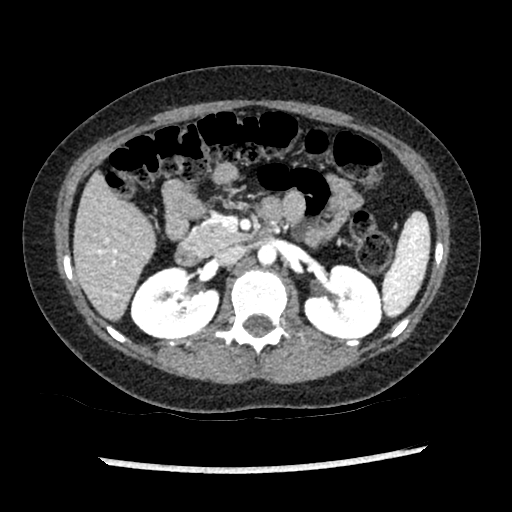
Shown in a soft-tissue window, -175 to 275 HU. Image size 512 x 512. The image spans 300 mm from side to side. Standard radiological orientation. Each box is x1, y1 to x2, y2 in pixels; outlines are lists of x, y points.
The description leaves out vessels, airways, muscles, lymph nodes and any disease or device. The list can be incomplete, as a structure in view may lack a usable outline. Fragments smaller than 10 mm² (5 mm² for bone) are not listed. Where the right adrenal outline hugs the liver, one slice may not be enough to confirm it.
Axial CT image, 9 y, female, IV contrast given.
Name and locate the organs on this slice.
Spinal canal: x1=245 y1=314 x2=270 y2=336
Liver: outline [96, 170, 114, 197, 133, 204, 147, 217, 155, 237, 153, 251, 143, 264, 117, 321, 106, 318, 91, 302, 80, 283, 74, 261, 78, 206]; about 27.0 cm² on this slice
Spleen: outline [414, 212, 422, 213, 427, 220, 429, 231, 427, 265, 421, 283, 411, 301, 401, 313, 390, 317, 386, 314, 383, 306, 382, 283, 394, 261, 397, 244, 406, 221]; about 10.8 cm² on this slice
Pancreas: outline [211, 222, 219, 222, 233, 232, 240, 232, 245, 234, 245, 241, 220, 249, 207, 257, 203, 257, 200, 250, 192, 245, 179, 245, 180, 242, 196, 228]; about 4.5 cm² on this slice
Duodenum: x1=174 y1=246 x2=200 y2=266; x1=251 y1=222 x2=271 y2=241; about 2.4 cm² on this slice
Small intestine: x1=161 y1=179 x2=206 y2=241; x1=211 y1=162 x2=239 y2=184; outline [267, 162, 282, 162, 333, 173, 347, 180, 364, 202, 348, 210, 349, 217, 328, 243, 311, 248, 291, 236, 290, 224, 286, 219, 267, 220, 256, 212, 256, 203, 270, 193, 256, 180, 258, 166]; about 29.6 cm² on this slice
Large intestine: outline [271, 109, 285, 110, 299, 121, 295, 142, 284, 153, 262, 155, 251, 163, 215, 159, 204, 177, 192, 181, 160, 173, 150, 187, 135, 183, 135, 192, 127, 199, 115, 196, 104, 179, 109, 169, 109, 152, 133, 136, 162, 126, 191, 122, 216, 111, 231, 110, 242, 118]; outline [312, 127, 321, 128, 330, 136, 341, 129, 352, 130, 375, 143, 381, 149, 384, 160, 383, 176, 379, 185, 375, 188, 365, 187, 359, 181, 340, 173, 323, 156, 305, 153, 302, 149, 302, 140, 306, 131]; x1=349 y1=208 x2=392 y2=275; about 50.5 cm² on this slice
Right kidney: outline [171, 267, 182, 268, 187, 274, 188, 283, 181, 292, 185, 301, 196, 294, 214, 289, 218, 295, 218, 303, 211, 319, 200, 330, 185, 337, 168, 339, 155, 337, 138, 326, 132, 318, 131, 305, 136, 291, 148, 278]; about 14.8 cm² on this slice
Left kidney: outline [338, 265, 352, 267, 364, 274, 374, 284, 379, 294, 380, 320, 377, 326, 365, 336, 339, 338, 328, 335, 315, 327, 305, 314, 304, 303, 311, 297, 326, 299, 335, 310, 338, 308, 338, 302, 349, 299, 346, 295, 336, 293, 329, 282, 330, 270]; about 13.1 cm² on this slice
Skeleton: x1=64 y1=256 x2=72 y2=279; x1=107 y1=326 x2=124 y2=341; outline [251, 270, 267, 271, 274, 274, 281, 281, 286, 293, 286, 303, 279, 316, 278, 324, 287, 335, 282, 334, 275, 344, 266, 343, 258, 352, 249, 343, 240, 344, 234, 338, 226, 343, 223, 337, 215, 334, 216, 332, 229, 331, 233, 326, 233, 318, 235, 317, 231, 294, 233, 286, 239, 277] with a hole [253, 313, 267, 315, 276, 327, 261, 338, 253, 337, 242, 327, 243, 321]; x1=347 y1=339 x2=358 y2=345; x1=391 y1=320 x2=407 y2=336; x1=435 y1=243 x2=442 y2=263
Outer skin contour: outline [235, 64, 318, 70, 378, 92, 410, 113, 437, 137, 460, 167, 473, 195, 481, 245, 475, 284, 463, 313, 428, 357, 395, 384, 364, 401, 328, 409, 250, 409, 219, 414, 185, 413, 150, 405, 119, 389, 84, 363, 49, 324, 30, 287, 22, 246, 24, 211, 36, 176, 58, 145, 90, 116, 140, 86, 180, 72]